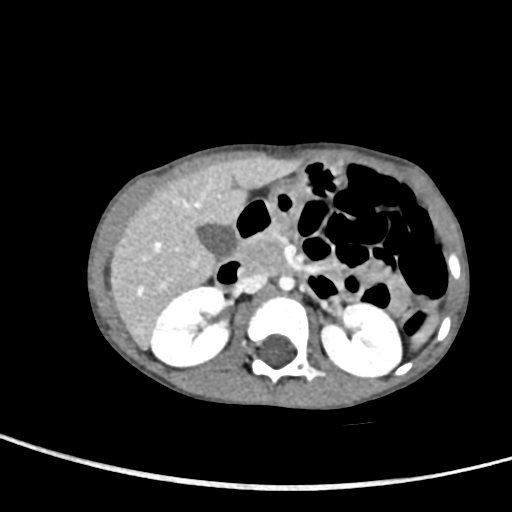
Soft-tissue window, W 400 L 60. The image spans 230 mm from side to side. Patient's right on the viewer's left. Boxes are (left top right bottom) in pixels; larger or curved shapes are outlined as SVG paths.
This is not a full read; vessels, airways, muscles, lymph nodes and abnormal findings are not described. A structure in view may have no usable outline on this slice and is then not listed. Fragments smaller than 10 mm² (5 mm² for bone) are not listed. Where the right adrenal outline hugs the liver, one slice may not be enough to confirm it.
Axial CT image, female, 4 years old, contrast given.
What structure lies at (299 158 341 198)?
Stomach.
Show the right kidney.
Outline M200 286L215 287L223 293L224 307L206 322L212 324L227 320V341L216 355L197 365L178 367L164 363L154 355L151 348V338L157 320L176 297Z; 9.6 cm².
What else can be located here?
- Spinal canal: (259 334 296 368)
- Liver: outline M260 158L299 159L301 162L281 177L248 187L245 199L231 221L202 219L195 223L193 235L213 260L212 271L205 280L181 291L164 305L152 326L147 348L140 347L120 316L111 283L114 253L129 221L150 197L183 176L221 162Z; 28.3 cm²
- Gallbladder: (195 222 238 260); 2.5 cm²
- Spleen: (413 314 438 347)
- Pancreas: (238 234 287 270); 2.8 cm²
- Duodenum: (214 256 246 293); outline M284 186L295 187L302 196L301 204L293 217L286 225L279 229L258 233L241 242L234 222L243 205L255 197L266 198L273 191Z; (304 272 340 301); 7.9 cm²
- Small intestine: outline M308 198L326 200L336 211L360 222L383 216L387 218L380 245L394 259L409 298L407 307L397 317L370 301H346L339 282L308 261L282 232Z; 15.6 cm²
- Large intestine: outline M338 159L370 164L403 180L425 205L443 244L449 270L447 296L410 338L404 335L398 321L410 307L411 297L395 256L383 244L390 218L384 214L358 219L331 204L330 199L344 183Z; 18.0 cm²
- Left kidney: outline M356 303L371 304L381 309L395 323L402 356L399 363L385 375L363 377L350 373L335 364L324 348L321 332L329 324L339 326L349 339L352 338L354 332L344 325L343 312L346 307Z; 8.9 cm²
- Bones: outline M277 297L292 299L304 309L308 329L305 358L322 375H315L309 380L305 375L287 374L281 375L273 381L268 375L254 372L252 364L257 359L272 369L279 370L290 363L298 354L292 341L281 333H271L257 341L248 334L251 319L257 310L264 303Z; (396 363 411 375); (438 318 450 340); (449 255 460 278)
- Skin surface: outline M302 142L344 143L397 156L421 169L438 188L459 224L468 266L465 313L445 354L429 371L405 387L365 403L333 410L212 405L178 393L138 370L106 340L95 321L88 296V253L98 221L110 200L135 176L198 150L236 143Z